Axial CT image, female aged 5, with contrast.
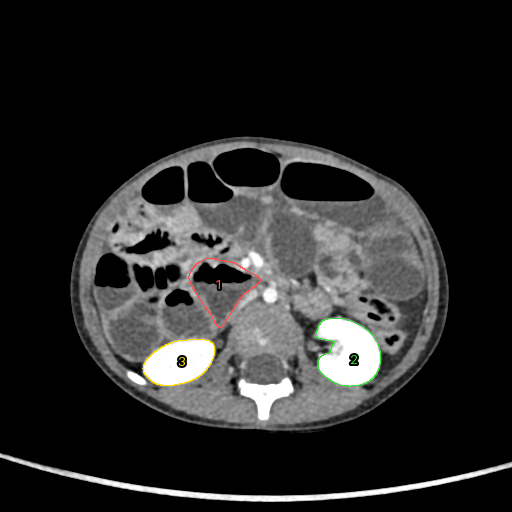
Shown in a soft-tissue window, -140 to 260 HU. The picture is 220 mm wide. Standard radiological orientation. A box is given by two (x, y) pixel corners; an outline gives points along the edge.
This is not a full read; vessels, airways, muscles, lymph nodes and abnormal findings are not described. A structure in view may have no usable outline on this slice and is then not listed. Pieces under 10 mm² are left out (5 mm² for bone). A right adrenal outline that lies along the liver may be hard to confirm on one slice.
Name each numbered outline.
1: duodenum
2: left kidney
3: right kidney
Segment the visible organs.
[{"structure": "spinal canal", "location": ["outline (262, 352) (276, 354) (282, 359) (284, 363) (284, 375) (276, 383) (253, 383) (247, 380) (244, 375) (244, 367) (247, 359) (253, 354)"]},
{"structure": "duodenum", "location": ["outline (205, 258) (234, 262) (261, 279) (240, 298) (221, 327) (214, 323) (188, 278) (194, 265)"]},
{"structure": "small intestine", "location": ["outline (244, 146) (268, 150) (285, 161) (340, 166) (366, 178) (409, 229) (425, 269) (423, 289) (413, 297) (398, 301) (368, 290) (337, 294) (312, 276) (277, 277) (267, 260) (256, 250) (247, 252) (238, 262) (209, 255) (190, 267) (186, 280) (217, 328) (216, 335) (171, 339) (140, 361) (124, 360) (110, 345) (104, 314) (92, 290) (94, 267) (110, 223) (139, 187) (157, 171)"]},
{"structure": "large intestine", "location": ["outline (309, 286) (318, 287) (330, 299) (334, 309) (329, 315) (311, 321) (293, 308) (294, 295) (298, 291)", "outline (353, 292) (374, 294) (390, 300) (399, 307) (401, 318) (397, 327) (407, 334) (407, 338) (398, 352) (393, 355) (385, 353) (375, 333) (366, 324) (347, 311) (346, 298)"]},
{"structure": "right kidney", "location": ["outline (187, 339) (205, 339) (213, 343) (214, 355) (207, 369) (195, 379) (184, 383) (160, 385) (152, 382) (143, 372) (142, 368) (145, 360) (165, 344)"]},
{"structure": "left kidney", "location": ["outline (327, 318) (351, 320) (363, 326) (373, 335) (380, 350) (380, 364) (372, 379) (360, 385) (339, 385) (319, 371) (317, 367) (319, 357) (328, 353) (334, 342) (315, 336) (318, 325)"]},
{"structure": "bones", "location": ["(127, 372)-(145, 384)", "outline (284, 378) (287, 378) (289, 380) (292, 387) (292, 391) (286, 396) (276, 398) (269, 408) (269, 415) (267, 419) (261, 420) (258, 417) (258, 407) (256, 402) (252, 398) (245, 396) (240, 392) (241, 389) (239, 382) (243, 380) (246, 383) (267, 385) (278, 384)"]},
{"structure": "skin surface", "location": ["outline (258, 141) (287, 141) (311, 146) (399, 184) (427, 217) (446, 267) (447, 314) (439, 340) (423, 366) (404, 386) (371, 411) (321, 431) (222, 431) (189, 425) (160, 413) (129, 395) (105, 374) (84, 346) (72, 314) (71, 275) (78, 245) (93, 215) (116, 189) (192, 148) (216, 142)"]}]